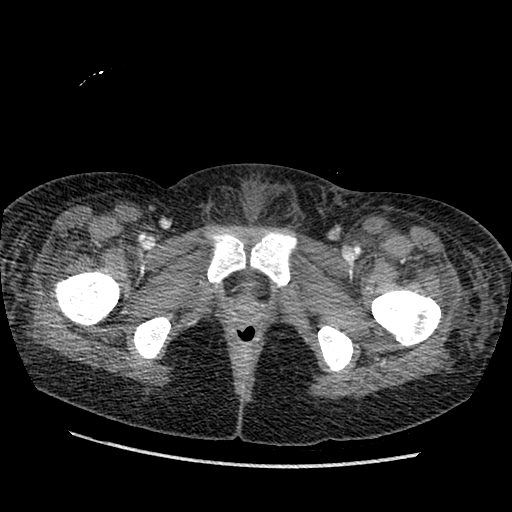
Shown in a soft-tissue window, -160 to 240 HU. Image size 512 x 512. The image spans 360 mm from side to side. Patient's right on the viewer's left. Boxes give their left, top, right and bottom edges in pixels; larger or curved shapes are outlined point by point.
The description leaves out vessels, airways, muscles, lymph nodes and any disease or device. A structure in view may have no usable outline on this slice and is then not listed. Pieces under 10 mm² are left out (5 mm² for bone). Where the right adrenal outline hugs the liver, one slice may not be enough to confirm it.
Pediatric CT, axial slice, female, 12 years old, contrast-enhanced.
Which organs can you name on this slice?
Urinary bladder, rectum, right proximal femur and left proximal femur.
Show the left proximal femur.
Outline (394, 290) (402, 290) (426, 297) (434, 301) (438, 306) (440, 313) (437, 323) (423, 340) (411, 345) (404, 345) (375, 318) (371, 308) (373, 300).
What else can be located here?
Urinary bladder: left=240, top=279, right=259, bottom=296
Rectum: left=226, top=317, right=263, bottom=353
Right proximal femur: outline (85, 272) (95, 272) (109, 276) (118, 286) (118, 296) (111, 310) (92, 325) (83, 325) (67, 318) (58, 303) (55, 290) (58, 282)
Other bones: left=134, top=317, right=170, bottom=357; left=207, top=235, right=245, bottom=282; left=250, top=233, right=295, bottom=285; left=317, top=326, right=353, bottom=371
Skin surface: outline (244, 163) (296, 168) (361, 192) (399, 192) (438, 200) (468, 214) (493, 235) (510, 254) (510, 296) (489, 359) (475, 386) (460, 404) (426, 423) (375, 439) (326, 441) (314, 445) (261, 445) (235, 439) (191, 439) (147, 431) (69, 405) (49, 396) (36, 385) (14, 339) (1, 295) (1, 217) (6, 208) (29, 190) (72, 174) (123, 172) (169, 185) (205, 168)